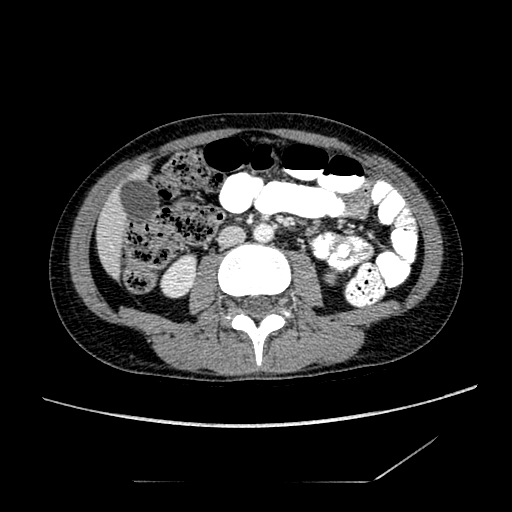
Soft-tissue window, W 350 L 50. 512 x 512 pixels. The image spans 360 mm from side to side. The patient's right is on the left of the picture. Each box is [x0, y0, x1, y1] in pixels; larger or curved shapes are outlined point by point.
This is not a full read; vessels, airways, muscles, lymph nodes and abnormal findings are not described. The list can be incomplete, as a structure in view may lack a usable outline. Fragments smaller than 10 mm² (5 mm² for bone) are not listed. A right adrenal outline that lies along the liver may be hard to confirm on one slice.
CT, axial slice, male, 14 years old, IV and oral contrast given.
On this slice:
Liver: outline 145,163 151,167 146,178 128,178 120,185 118,190 118,199 125,214 125,221 121,236 119,279 116,280 103,267 99,258 96,244 97,220 104,202 115,187 130,173. Gallbladder: [119, 180, 158, 219]. Small bowel at outline 229,136 239,136 253,144 301,143 345,154 359,160 394,186 405,198 418,227 418,242 407,278 394,287 388,287 376,261 367,260 340,271 329,267 326,261 317,259 311,252 312,240 325,231 361,237 378,253 390,250 393,247 392,227 378,220 376,204 370,207 366,219 336,219 325,215 308,218 280,211 267,214 252,206 239,213 227,211 220,203 219,193 229,174 206,161 204,146. The large bowel is at outline 196,147 202,148 203,159 209,167 227,174 218,192 203,198 221,208 225,217 207,245 183,250 169,261 151,289 138,295 130,293 121,279 126,222 144,222 159,212 160,195 151,177 171,155; [344, 262, 386, 306]. Right kidney at [161, 253, 196, 298]. The left kidney is at [322, 270, 339, 286]. The bone is at outline 245,244 269,247 283,255 289,267 290,280 282,291 274,294 259,293 235,296 222,290 218,281 220,265 232,250; outline 240,314 247,316 257,328 260,326 262,321 270,314 279,315 284,320 284,324 280,328 271,331 265,337 262,346 261,362 259,365 256,361 253,346 254,345 249,335 243,330 238,330 234,328 231,324 232,320 237,315. Body surface (skin): outline 230,112 295,112 341,122 385,144 433,186 455,223 461,243 463,273 451,314 427,344 402,359 373,367 298,379 227,382 121,371 100,362 77,344 58,315 48,275 52,239 68,201 95,168 138,136 176,120.